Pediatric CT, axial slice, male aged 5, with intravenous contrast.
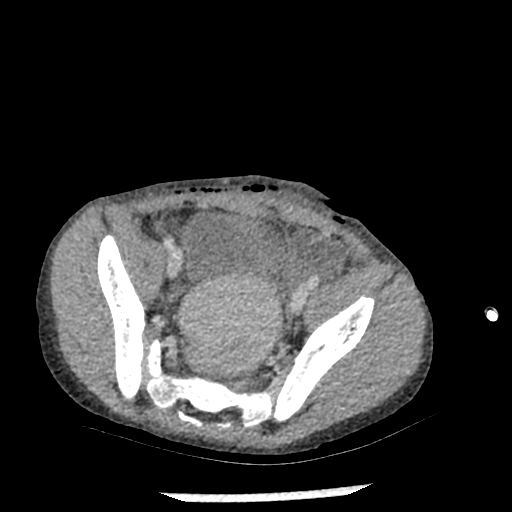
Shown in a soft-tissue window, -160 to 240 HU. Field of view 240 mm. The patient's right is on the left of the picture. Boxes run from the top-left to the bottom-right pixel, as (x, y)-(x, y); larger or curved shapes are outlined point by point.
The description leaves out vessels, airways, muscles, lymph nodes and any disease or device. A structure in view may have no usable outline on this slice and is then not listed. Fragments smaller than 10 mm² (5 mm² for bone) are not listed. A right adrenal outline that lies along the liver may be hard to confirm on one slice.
Structures:
- Small intestine: outline (303, 228) (316, 230) (340, 242) (346, 249) (346, 258) (341, 269) (331, 278) (324, 279) (314, 273) (284, 292) (274, 279) (263, 273) (273, 252) (271, 230) (275, 229) (286, 237)
- Large intestine: outline (231, 270) (252, 272) (273, 281) (279, 292) (283, 314) (281, 328) (271, 349) (258, 366) (245, 372) (195, 347) (178, 325) (178, 309) (184, 295) (201, 280)
- Urinary bladder: outline (205, 213) (234, 216) (262, 227) (271, 242) (266, 263) (258, 269) (223, 269) (197, 278) (188, 277) (184, 234) (191, 220)
- Rectum: outline (187, 344) (219, 364) (234, 370) (235, 374) (231, 377) (217, 377) (203, 374) (193, 370) (188, 365) (183, 354) (184, 348)
- Bones: outline (108, 235) (113, 238) (118, 248) (123, 266) (144, 313) (141, 333) (143, 345) (141, 380) (131, 397) (122, 392) (117, 380) (113, 319) (97, 271) (100, 244); outline (155, 340) (160, 344) (158, 356) (162, 374) (182, 380) (202, 379) (220, 384) (239, 395) (250, 396) (266, 393) (271, 402) (270, 414) (257, 423) (247, 426) (243, 417) (244, 410) (236, 404) (216, 411) (209, 411) (200, 409) (185, 397) (176, 397) (170, 405) (165, 407) (157, 405) (147, 388) (149, 381) (154, 377) (149, 372) (148, 356) (150, 346); (179, 412)-(200, 425); outline (362, 296) (373, 300) (373, 308) (359, 341) (322, 375) (297, 410) (285, 419) (277, 419) (274, 413) (278, 395) (308, 338) (323, 323)
- Skin surface: outline (219, 177) (281, 179) (305, 184) (338, 212) (366, 227) (408, 270) (428, 308) (433, 343) (425, 378) (401, 408) (322, 447) (292, 455) (260, 457) (199, 449) (120, 425) (87, 410) (60, 386) (42, 353) (36, 297) (46, 252) (61, 227) (80, 208) (104, 196) (164, 182)